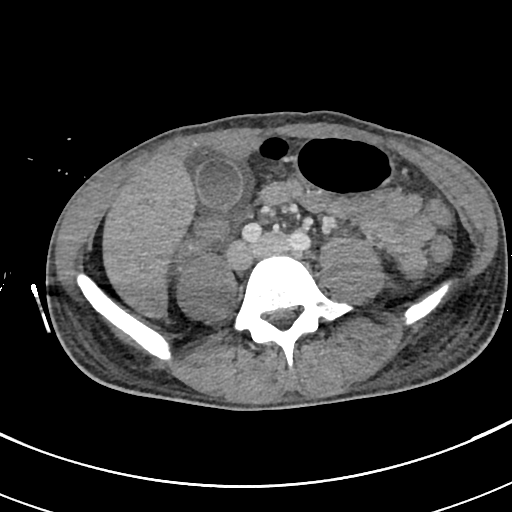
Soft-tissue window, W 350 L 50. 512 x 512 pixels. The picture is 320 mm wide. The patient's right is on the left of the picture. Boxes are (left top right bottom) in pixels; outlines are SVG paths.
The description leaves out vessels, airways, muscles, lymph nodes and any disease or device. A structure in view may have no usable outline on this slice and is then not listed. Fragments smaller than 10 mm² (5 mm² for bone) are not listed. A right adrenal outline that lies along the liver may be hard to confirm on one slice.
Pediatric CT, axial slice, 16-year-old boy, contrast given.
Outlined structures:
- Liver: outline M164 153L174 154L182 161L196 202L189 227L169 259L166 312L160 318H152L132 308L113 287L104 266L102 238L107 217L122 187L149 159Z; (210 136 260 158)
- Gallbladder: (195 157 242 209)
- Stomach: outline M312 137L351 138L382 148L391 157L389 180L377 189L353 195H333L311 186L296 169L294 159L301 144Z
- Duodenum: (256 214 278 225)
- Small intestine: outline M293 173L311 188L334 197L359 196L390 187L419 196L423 200V215L436 229L421 246L427 261L425 274L418 279L404 277L395 259L348 219L325 212H310L294 199L265 205L260 195L262 187L285 180Z
- Large intestine: outline M202 217L222 218L229 223L230 231L225 239L216 247L204 251L187 261H182L176 255L178 247L186 237L194 232L193 228L196 221Z; (256 135 290 162); (423 198 453 227); (431 235 452 263)
- Bones: outline M80 275L87 277L119 308L160 335L167 344L169 357L163 359L154 355L100 313L84 295L77 280Z; outline M274 256H287L298 261L326 298L350 307L333 319L320 315L315 330L300 334L294 342L291 365L283 348L275 341L256 342L247 328L238 329L235 326L253 269L262 260Z with a hole M297 304H301L304 310L285 331H280L259 316L264 311Z; outline M445 285L447 286V288L439 301L426 314L408 323L405 315L406 312L413 305L420 303Z
- Skin surface: outline M314 110L340 112L428 140L459 157L487 184L499 206L510 247V290L497 329L484 349L456 372L421 387L335 403L256 411L220 409L133 395L107 387L82 371L64 350L53 327L47 301L46 270L52 232L62 210L78 188L119 155L174 128L240 114Z